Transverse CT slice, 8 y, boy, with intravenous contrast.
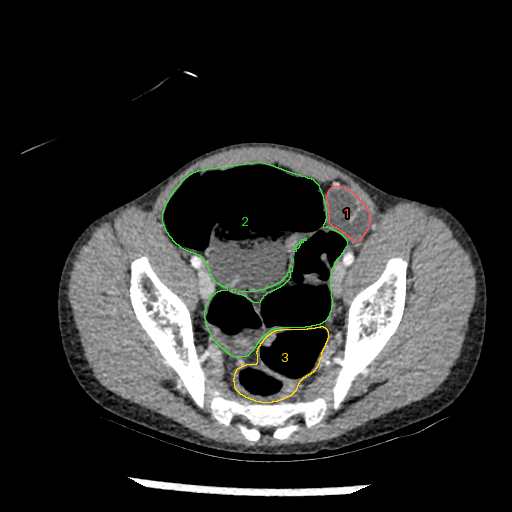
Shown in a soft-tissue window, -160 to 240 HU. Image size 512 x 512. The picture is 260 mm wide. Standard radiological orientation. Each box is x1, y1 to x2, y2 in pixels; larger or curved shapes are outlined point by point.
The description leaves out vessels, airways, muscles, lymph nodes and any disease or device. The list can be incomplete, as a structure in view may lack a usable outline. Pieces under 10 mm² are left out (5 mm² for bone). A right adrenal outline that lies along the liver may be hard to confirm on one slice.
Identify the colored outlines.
1: small intestine
2: large intestine
3: rectum
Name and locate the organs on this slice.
Large intestine at outline [252, 162, 270, 164, 313, 179, 319, 185, 325, 203, 323, 226, 341, 233, 347, 240, 347, 246, 331, 270, 332, 305, 327, 319, 311, 326, 272, 329, 248, 355, 237, 357, 227, 353, 212, 339, 204, 318, 210, 297, 227, 288, 213, 280, 199, 255, 181, 248, 172, 240, 164, 228, 162, 212, 175, 188, 192, 172] with a hole [288, 272, 289, 278, 267, 292, 259, 302, 238, 292, 270, 287, 280, 282]. Rectum: outline [320, 326, 327, 329, 328, 338, 319, 363, 313, 372, 299, 382, 291, 395, 277, 401, 260, 402, 245, 397, 235, 389, 233, 378, 236, 369, 257, 362, 257, 348, 268, 334, 281, 329]. The small intestine is at x1=326 y1=186 x2=370 y2=241. Bones: outline [141, 257, 147, 259, 158, 279, 185, 305, 189, 313, 193, 344, 204, 376, 201, 405, 166, 361, 135, 314, 130, 297, 132, 264]; outline [215, 398, 222, 398, 243, 406, 301, 404, 321, 399, 325, 403, 325, 408, 320, 419, 312, 425, 307, 423, 305, 414, 300, 411, 288, 416, 279, 424, 255, 423, 242, 413, 236, 412, 225, 424, 220, 422, 215, 416, 212, 407, 212, 401]; x1=242 y1=428 x2=259 y2=440; x1=274 y1=426 x2=294 y2=439; outline [393, 258, 400, 258, 406, 263, 405, 298, 400, 321, 365, 370, 355, 375, 343, 398, 336, 405, 334, 387, 342, 368, 339, 360, 344, 356, 346, 348, 350, 307, 354, 299, 381, 276, 387, 263]. The skin surface is at outline [243, 143, 273, 143, 311, 152, 386, 192, 437, 206, 463, 226, 483, 269, 485, 327, 473, 374, 458, 397, 444, 410, 393, 433, 340, 449, 304, 455, 246, 455, 187, 443, 122, 419, 101, 407, 82, 388, 66, 359, 58, 322, 60, 277, 74, 242, 95, 219, 143, 194, 198, 158, 214, 150].